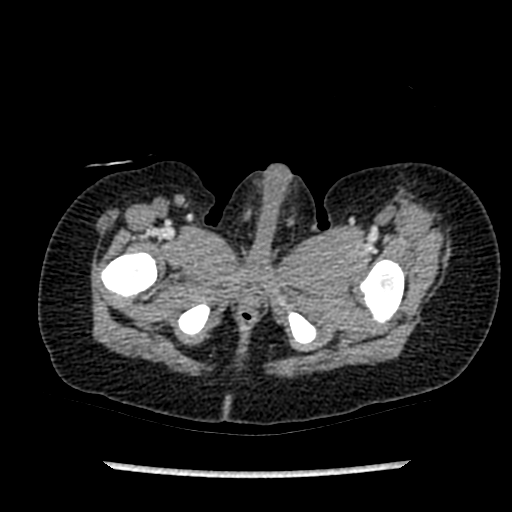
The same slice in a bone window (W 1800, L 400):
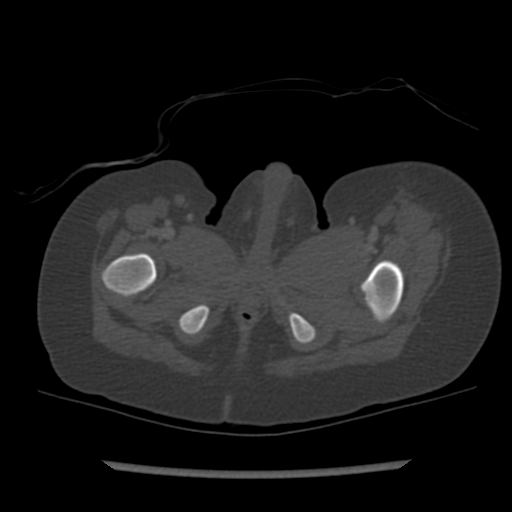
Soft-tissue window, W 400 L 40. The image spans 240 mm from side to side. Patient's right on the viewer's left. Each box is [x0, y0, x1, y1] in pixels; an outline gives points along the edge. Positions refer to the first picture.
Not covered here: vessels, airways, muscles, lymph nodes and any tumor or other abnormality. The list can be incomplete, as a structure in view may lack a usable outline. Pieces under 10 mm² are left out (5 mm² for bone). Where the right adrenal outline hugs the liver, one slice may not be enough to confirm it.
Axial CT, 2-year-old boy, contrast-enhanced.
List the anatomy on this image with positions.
- Right proximal femur: outline 141,252 147,253 153,258 157,269 157,277 149,287 139,293 122,296 114,293 103,284 102,273 114,259 122,255
- Rectum: [236, 304, 257, 331]
- Left proximal femur: outline 384,260 395,263 402,271 403,293 401,301 395,311 383,321 373,314 370,306 365,300 360,285 373,267 378,262
- Other bones: outline 200,304 204,304 209,309 207,319 203,327 199,331 194,334 187,334 180,328 178,320 181,315 185,312; outline 292,312 299,314 315,329 315,336 312,340 306,343 301,343 295,339 288,318
- Outer skin contour: outline 163,161 178,162 190,168 220,200 248,176 269,166 287,168 317,194 325,192 351,173 385,164 419,162 451,172 478,197 497,240 500,286 495,313 485,339 465,369 435,390 344,415 299,423 271,426 200,423 131,407 72,387 56,371 38,322 39,279 50,238 71,203 96,180 119,170